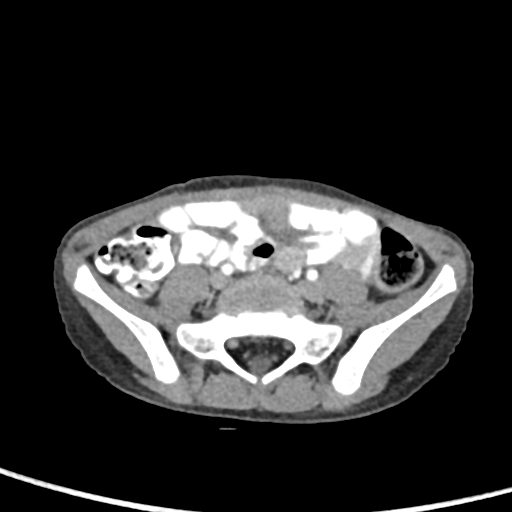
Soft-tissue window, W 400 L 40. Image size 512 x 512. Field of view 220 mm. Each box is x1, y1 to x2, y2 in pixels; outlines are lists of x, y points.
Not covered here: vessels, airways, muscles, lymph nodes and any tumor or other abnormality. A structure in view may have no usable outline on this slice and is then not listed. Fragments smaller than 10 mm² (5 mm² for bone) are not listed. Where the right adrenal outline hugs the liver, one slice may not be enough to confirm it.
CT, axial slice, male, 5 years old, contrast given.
On this slice:
- Small bowel: outline [266, 193, 280, 193, 337, 210, 359, 210, 372, 218, 379, 228, 371, 282, 347, 269, 325, 264, 301, 267, 290, 274, 270, 268, 240, 272, 227, 260, 214, 267, 179, 264, 173, 248, 173, 234, 156, 218, 158, 211, 182, 202, 231, 200]
- Large bowel: outline [141, 223, 156, 224, 170, 232, 172, 236, 170, 247, 175, 258, 174, 268, 163, 279, 157, 290, 147, 298, 130, 295, 112, 275, 100, 273, 94, 265, 94, 252, 101, 244]; outline [384, 224, 388, 224, 408, 236, 417, 246, 423, 260, 423, 269, 419, 280, 408, 289, 398, 293, 381, 291, 374, 281, 373, 268, 378, 234]
- Bone: outline [83, 265, 87, 267, 98, 286, 112, 301, 127, 312, 150, 323, 159, 332, 178, 371, 174, 381, 166, 383, 158, 379, 147, 352, 129, 327, 111, 311, 74, 287, 77, 271]; outline [275, 311, 281, 311, 289, 318, 299, 314, 315, 324, 337, 326, 341, 329, 339, 340, 317, 363, 303, 361, 267, 383, 262, 381, 263, 377, 278, 368, 296, 350, 293, 342, 287, 338, 250, 333, 232, 336, 224, 341, 226, 353, 240, 368, 254, 376, 255, 382, 217, 359, 197, 356, 178, 340, 177, 330, 182, 324, 200, 324, 221, 313, 236, 317, 242, 312]; outline [445, 265, 453, 270, 455, 289, 413, 314, 392, 331, 373, 353, 363, 371, 359, 386, 349, 394, 339, 392, 332, 381, 340, 360, 352, 348, 360, 335, 368, 328, 390, 320, 414, 305, 430, 288]
- Body surface (skin): outline [226, 174, 322, 182, 455, 234, 471, 257, 473, 303, 465, 331, 446, 365, 419, 390, 392, 407, 346, 421, 299, 425, 233, 421, 173, 411, 125, 393, 94, 371, 70, 341, 56, 302, 53, 265, 64, 236, 77, 223, 94, 214, 164, 187]